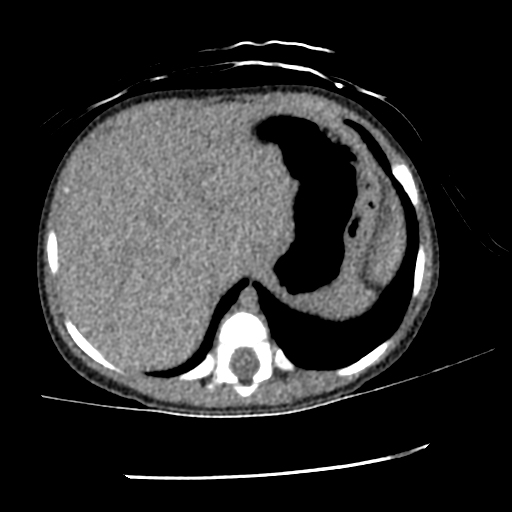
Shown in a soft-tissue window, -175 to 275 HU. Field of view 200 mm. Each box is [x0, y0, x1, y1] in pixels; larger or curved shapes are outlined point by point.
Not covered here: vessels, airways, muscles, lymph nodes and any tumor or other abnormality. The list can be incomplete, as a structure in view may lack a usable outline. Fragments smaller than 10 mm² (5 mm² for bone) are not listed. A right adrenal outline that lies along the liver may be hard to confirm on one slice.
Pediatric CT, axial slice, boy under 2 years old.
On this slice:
Vertebral canal: [230, 349, 260, 379]
Right lung: outline 242,281 245,281 245,286 239,290 236,299 219,318 217,326 215,328 215,332 213,334 213,338 211,340 211,345 206,351 203,358 196,365 194,365 186,371 182,371 180,373 175,374 167,373 168,371 183,366 200,349 220,301 239,282
Left lung: outline 392,178 407,197 417,224 413,284 403,316 388,337 357,360 332,369 301,367 287,357 272,334 256,286 264,288 286,308 322,322 341,324 367,314 397,276 408,247 406,210; outline 358,128 364,130 377,143 387,161 390,170 390,176 380,164 376,156 368,146 368,144 362,138
Esophagus: [246, 254, 274, 279]
Liver: outline 222,102 259,103 280,109 278,113 267,113 255,120 249,134 257,144 278,157 288,189 286,237 277,249 257,253 248,261 243,273 216,302 197,347 185,360 162,369 116,362 100,353 81,335 62,300 57,270 58,221 64,196 89,150 109,132 153,114; outline 387,181 392,186 401,207 405,230 405,246 393,275 384,287 376,290 362,279 362,275 367,256 378,230 384,201 385,183
Spleen: outline 355,277 361,280 368,290 375,292 378,295 366,310 352,317 330,319 315,313 306,307 306,303 329,293 345,281
Stomach: outline 284,112 314,116 342,128 360,145 382,182 376,228 358,268 333,288 300,303 283,299 268,282 272,265 290,230 290,190 279,154 251,135 259,119
Bone: [47, 232, 58, 272]; outline 67,322 70,322 82,336 101,354 103,358 116,369 106,367 88,355 74,341 68,331 66,325; outline 238,312 250,313 264,327 266,335 264,341 268,343 271,351 270,376 259,382 249,395 242,396 238,393 234,386 247,387 252,385 253,376 260,367 255,351 251,347 240,346 233,351 228,364 231,372 237,378 236,383 217,383 214,380 216,378 216,363 204,376 194,379 181,379 181,376 201,364 208,355 215,360 217,359 221,328 227,319; [275, 350, 291, 368]; outline 385,343 387,343 387,346 384,351 377,359 363,369 349,375 341,375 338,373 340,370 356,363; [393, 164, 417, 204]; [414, 249, 424, 294]
Body surface (skin): outline 252,84 313,84 336,90 362,106 389,135 411,163 427,204 437,248 437,277 433,293 415,332 397,358 342,399 293,413 261,417 188,417 149,409 117,397 85,379 62,356 50,334 40,301 36,269 38,230 46,195 74,137 93,116 111,104 134,94 162,88